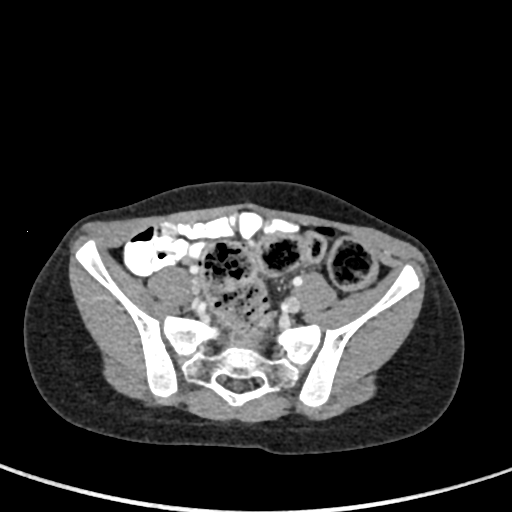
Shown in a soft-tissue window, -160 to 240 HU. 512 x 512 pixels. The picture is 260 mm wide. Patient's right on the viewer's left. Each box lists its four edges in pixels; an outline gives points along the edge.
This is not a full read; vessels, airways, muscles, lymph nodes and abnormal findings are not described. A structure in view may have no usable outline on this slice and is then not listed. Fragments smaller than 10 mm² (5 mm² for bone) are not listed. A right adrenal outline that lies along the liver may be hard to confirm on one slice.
Axial CT, 6 y, girl, contrast given.
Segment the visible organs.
Small intestine: outline (244, 210) (298, 222) (299, 231) (278, 229) (271, 233) (262, 232) (253, 245) (232, 238) (211, 239) (201, 248) (196, 263) (168, 264) (147, 276) (135, 275) (124, 263) (123, 247) (126, 239) (151, 224) (161, 221) (201, 222)
Large intestine: outline (279, 230) (294, 234) (310, 230) (329, 240) (341, 235) (351, 236) (374, 255) (379, 264) (379, 275) (373, 283) (356, 291) (336, 287) (328, 275) (327, 262) (303, 265) (280, 276) (267, 278) (264, 285) (274, 324) (264, 344) (254, 349) (233, 341) (210, 309) (199, 276) (199, 256) (212, 240) (232, 239) (252, 247) (261, 234) (273, 234)
Skeleton: outline (91, 240) (95, 244) (103, 266) (119, 290) (138, 309) (159, 323) (160, 337) (171, 361) (176, 383) (175, 391) (165, 397) (155, 394) (150, 388) (140, 333) (130, 313) (120, 300) (98, 281) (76, 257) (78, 250); outline (169, 316) (206, 321) (215, 330) (214, 336) (195, 348) (205, 358) (219, 356) (229, 348) (242, 348) (254, 352) (262, 360) (277, 362) (287, 359) (288, 353) (278, 338) (288, 328) (315, 325) (319, 328) (319, 342) (307, 361) (294, 364) (297, 377) (289, 387) (274, 389) (240, 405) (232, 405) (210, 387) (187, 379) (183, 369) (187, 358) (176, 351) (163, 329) (164, 321) with a hole (221, 373) (241, 377) (258, 375) (263, 379) (262, 386) (251, 392) (235, 394) (215, 381) (215, 377); outline (405, 266) (410, 266) (413, 269) (417, 276) (418, 286) (388, 307) (369, 317) (357, 328) (343, 347) (326, 400) (316, 406) (304, 403) (300, 394) (323, 346) (327, 330) (340, 328) (366, 313) (386, 294)
Outer skin contour: outline (213, 181) (284, 181) (317, 188) (402, 230) (427, 249) (453, 297) (463, 330) (463, 364) (457, 388) (447, 408) (431, 425) (410, 437) (377, 447) (321, 455) (282, 455) (236, 447) (126, 441) (78, 427) (48, 405) (32, 379) (26, 360) (24, 314) (32, 286) (62, 238) (78, 221) (91, 214) (125, 206) (173, 188)